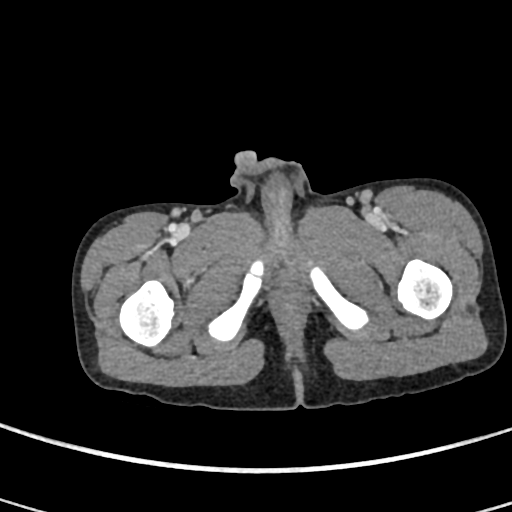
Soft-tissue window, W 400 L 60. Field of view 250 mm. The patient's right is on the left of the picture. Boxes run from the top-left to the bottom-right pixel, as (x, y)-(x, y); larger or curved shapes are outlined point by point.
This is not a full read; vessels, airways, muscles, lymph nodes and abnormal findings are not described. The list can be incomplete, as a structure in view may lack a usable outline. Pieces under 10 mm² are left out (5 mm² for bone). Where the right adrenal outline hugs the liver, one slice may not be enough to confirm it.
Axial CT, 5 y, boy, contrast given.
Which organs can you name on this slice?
Gonad (testis), right proximal femur and left proximal femur.
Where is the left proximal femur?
At (398, 259)-(452, 318).
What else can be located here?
- Gonad (testis): (230, 172)-(242, 185)
- Right proximal femur: outline (150, 280) (156, 280) (163, 286) (173, 303) (173, 314) (170, 320) (170, 327) (165, 335) (156, 344) (149, 346) (139, 343) (128, 336) (120, 325) (119, 316) (123, 303)
- Other bones: outline (256, 261) (260, 261) (263, 266) (263, 271) (258, 277) (261, 280) (261, 283) (245, 312) (237, 332) (231, 339) (228, 340) (223, 341) (213, 337) (209, 332) (210, 323) (236, 303) (242, 292) (244, 279) (250, 272) (250, 268) (253, 263); outline (315, 267) (321, 270) (335, 290) (343, 298) (365, 312) (368, 319) (361, 327) (357, 329) (351, 329) (345, 326) (317, 292) (310, 276) (311, 271)
- Skin surface: outline (246, 153) (292, 162) (314, 186) (327, 192) (394, 178) (432, 178) (460, 190) (476, 208) (489, 236) (501, 296) (510, 320) (507, 324) (510, 337) (497, 360) (480, 373) (428, 391) (357, 405) (288, 411) (184, 407) (112, 391) (95, 383) (80, 361) (72, 317) (72, 271) (85, 234) (102, 217) (123, 208) (156, 202) (205, 205) (220, 200) (230, 188) (228, 178) (232, 176) (236, 161)